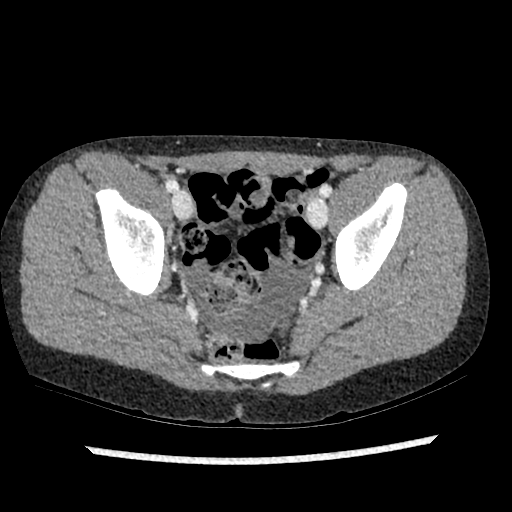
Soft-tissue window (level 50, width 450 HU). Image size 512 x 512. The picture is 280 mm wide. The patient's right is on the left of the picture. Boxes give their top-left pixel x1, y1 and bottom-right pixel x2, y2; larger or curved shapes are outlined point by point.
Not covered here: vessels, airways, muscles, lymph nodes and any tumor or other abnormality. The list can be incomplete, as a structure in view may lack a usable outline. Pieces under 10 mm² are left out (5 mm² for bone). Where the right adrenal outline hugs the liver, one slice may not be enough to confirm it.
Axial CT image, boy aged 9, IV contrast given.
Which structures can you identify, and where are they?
| Structure | Location |
|---|---|
| Large intestine | outline [323, 165, 332, 173, 308, 200, 305, 212, 308, 222, 323, 235, 321, 254, 304, 268, 294, 266, 287, 259, 272, 264, 260, 276, 263, 293, 258, 298, 237, 312, 228, 315, 213, 313, 188, 283, 180, 267, 180, 224, 186, 219, 195, 219, 233, 237, 240, 236, 273, 219, 278, 213, 280, 205, 271, 190, 273, 176, 303, 175] |
| Small intestine | outline [241, 167, 269, 176, 269, 190, 278, 206, 276, 213, 251, 226, 241, 226, 232, 221, 215, 226, 207, 225, 194, 212, 193, 200, 184, 182, 186, 177, 197, 171, 228, 173] |
| Rectum | outline [222, 333, 243, 336, 251, 339, 260, 339, 269, 336, 279, 346, 281, 358, 274, 362, 221, 363, 215, 361, 208, 355, 205, 345, 209, 337] |
| Skeleton | outline [108, 188, 116, 190, 130, 205, 148, 212, 162, 229, 162, 271, 157, 286, 147, 295, 129, 289, 120, 280, 109, 260, 100, 207, 95, 195, 101, 189]; outline [292, 362, 297, 362, 299, 366, 297, 370, 290, 376, 286, 375, 281, 371, 277, 371, 267, 373, 255, 378, 241, 378, 230, 375, 217, 369, 210, 375, 202, 370, 203, 365, 213, 367, 242, 364, 272, 366, 276, 364, 288, 364]; outline [396, 182, 405, 188, 407, 195, 402, 223, 394, 244, 367, 283, 356, 290, 348, 289, 340, 279, 335, 262, 337, 236, 342, 228, 374, 204, 384, 188] |
| Outer skin contour | outline [152, 135, 368, 140, 415, 148, 440, 161, 469, 194, 481, 223, 488, 255, 487, 320, 472, 355, 443, 379, 390, 403, 298, 424, 257, 425, 164, 419, 68, 391, 36, 377, 20, 354, 1, 298, 1, 220, 25, 180, 54, 156, 97, 140] |